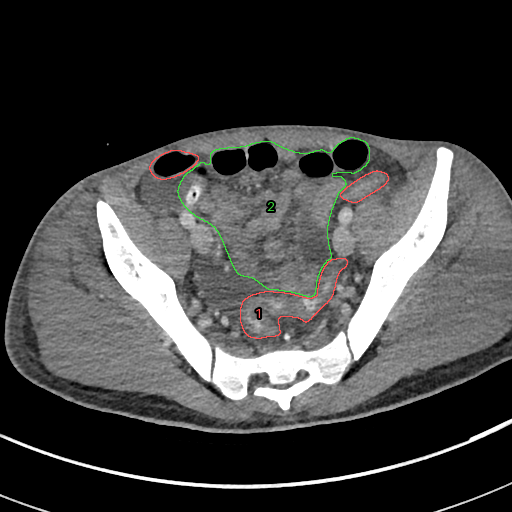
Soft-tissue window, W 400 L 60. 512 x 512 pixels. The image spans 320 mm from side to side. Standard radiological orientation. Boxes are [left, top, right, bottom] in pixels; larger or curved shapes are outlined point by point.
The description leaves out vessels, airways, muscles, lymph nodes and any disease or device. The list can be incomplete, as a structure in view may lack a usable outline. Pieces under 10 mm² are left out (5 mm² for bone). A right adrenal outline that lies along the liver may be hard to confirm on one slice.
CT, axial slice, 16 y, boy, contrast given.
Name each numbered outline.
1: large bowel
2: small bowel
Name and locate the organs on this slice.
Large bowel at [149, 150, 198, 179]; outline 336,258 345,258 347,264 337,276 331,298 311,319 305,322 297,317 281,316 278,319 280,333 275,336 255,338 244,332 240,322 240,307 245,298 264,291 284,292 311,298 317,294 324,266 328,261; outline 376,170 384,172 388,176 388,180 386,183 379,189 357,202 348,201 340,196 340,193 351,183 365,174; area 20.9 cm². Small bowel at outline 349,137 367,143 369,160 354,173 332,174 341,176 346,184 337,195 328,221 331,257 319,272 312,296 268,289 253,278 238,274 215,228 191,213 178,196 183,176 200,162 208,164 210,153 215,149 271,141 300,153 320,149 330,152; area 72.2 cm². Bone at outline 99,201 113,210 141,253 172,279 185,315 209,344 211,378 217,347 231,356 244,359 275,351 310,352 326,346 342,332 350,357 340,377 330,384 313,383 293,396 286,410 275,400 255,395 255,390 259,387 287,389 307,379 310,375 307,370 299,369 292,380 284,383 271,382 265,371 254,372 247,377 244,397 232,399 225,395 211,379 208,381 197,372 163,328 112,273 97,220 96,205; outline 440,147 448,149 453,155 443,235 430,256 406,282 377,333 356,360 348,339 349,323 365,295 375,262 407,232 420,212 432,182. The body surface (skin) is at outline 271,124 331,126 400,140 438,140 460,146 483,162 511,197 510,362 426,399 369,417 252,434 206,433 96,411 37,386 14,366 1,338 12,284 38,224 64,193 91,174 164,149 189,136 226,128.